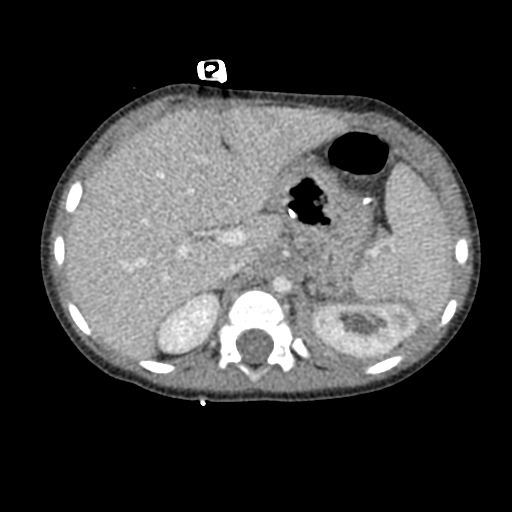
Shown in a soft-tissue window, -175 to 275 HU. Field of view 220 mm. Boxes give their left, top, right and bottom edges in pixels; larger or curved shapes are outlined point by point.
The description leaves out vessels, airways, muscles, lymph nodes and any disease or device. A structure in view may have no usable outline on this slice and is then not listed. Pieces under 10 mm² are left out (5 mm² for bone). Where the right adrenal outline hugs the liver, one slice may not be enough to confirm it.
Axial CT image, 2-year-old male, contrast-enhanced.
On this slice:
Liver: outline (246, 106) (310, 109) (334, 116) (348, 127) (298, 154) (275, 174) (262, 207) (278, 215) (282, 221) (281, 234) (271, 254) (180, 302) (159, 323) (153, 340) (156, 352) (145, 358) (128, 357) (110, 347) (97, 334) (78, 308) (68, 283) (68, 231) (90, 177) (114, 146) (156, 118) (187, 107). The right kidney is at outline (205, 292) (214, 293) (218, 300) (217, 317) (208, 335) (199, 345) (190, 350) (181, 353) (164, 351) (156, 340) (163, 321) (184, 302). Vertebral canal at outline (251, 328) (256, 328) (267, 332) (271, 336) (273, 343) (272, 349) (268, 356) (259, 363) (251, 363) (245, 361) (240, 356) (236, 347) (236, 339) (238, 335) (242, 331). Stomach: outline (308, 155) (323, 160) (348, 187) (377, 199) (373, 233) (340, 297) (316, 297) (308, 292) (306, 259) (292, 240) (282, 217) (266, 208) (279, 174). The left kidney is at outline (330, 302) (402, 302) (413, 313) (419, 326) (410, 336) (380, 356) (347, 355) (325, 345) (312, 330) (310, 317) (313, 309). Large bowel: outline (355, 129) (369, 130) (380, 135) (391, 148) (391, 160) (388, 166) (376, 177) (364, 179) (343, 175) (337, 172) (325, 158) (325, 149) (335, 137). Spleen: outline (398, 161) (412, 168) (431, 188) (445, 215) (451, 239) (452, 268) (447, 298) (436, 318) (423, 327) (406, 299) (362, 300) (354, 295) (351, 287) (357, 268) (391, 239) (385, 212) (385, 188) (388, 175). Bone at left=54, top=236, right=64, bottom=264; left=66, top=182, right=81, bottom=211; left=69, top=304, right=90, bottom=334; left=140, top=360, right=173, bottom=373; outline (253, 290) (269, 294) (281, 308) (283, 314) (281, 321) (289, 328) (292, 338) (288, 347) (293, 364) (287, 370) (284, 370) (278, 363) (268, 362) (267, 359) (273, 350) (274, 341) (265, 330) (258, 327) (244, 329) (237, 336) (235, 345) (240, 355) (239, 361) (230, 361) (224, 367) (219, 364) (222, 357) (220, 331) (225, 325) (231, 324) (229, 313) (235, 301) (244, 293); left=292, top=338, right=307, bottom=356; left=367, top=356, right=401, bottom=373; left=441, top=300, right=456, bottom=324; left=455, top=239, right=467, bottom=263. Body surface (skin): outline (190, 82) (202, 89) (217, 87) (372, 98) (403, 113) (441, 146) (457, 169) (473, 206) (480, 241) (480, 271) (465, 319) (450, 341) (429, 362) (397, 383) (348, 397) (311, 401) (199, 402) (169, 397) (118, 379) (97, 367) (76, 347) (53, 311) (42, 276) (42, 227) (55, 186) (76, 152) (113, 113) (148, 92).